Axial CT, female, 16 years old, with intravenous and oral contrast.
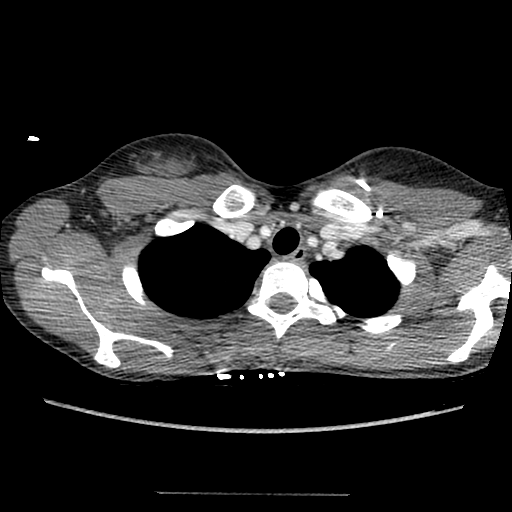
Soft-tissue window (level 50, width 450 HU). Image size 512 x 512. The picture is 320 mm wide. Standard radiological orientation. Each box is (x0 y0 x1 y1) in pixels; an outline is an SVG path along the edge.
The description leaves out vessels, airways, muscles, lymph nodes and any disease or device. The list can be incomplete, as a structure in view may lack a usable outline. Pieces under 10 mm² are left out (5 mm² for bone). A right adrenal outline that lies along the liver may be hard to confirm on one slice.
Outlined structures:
| Label | Position |
|---|---|
| Spinal canal | (270 293 294 312) |
| Right lung | outline M193 226H208L246 250H265L269 254L253 280L247 298L238 307L212 317L181 315L165 309L146 292L140 278V257L153 242L177 236Z |
| Left lung | outline M359 246L375 251L385 261L397 281V294L393 302L376 315H353L345 311L326 294L320 281L310 272V267L315 262L342 260L353 248Z |
| Esophagus | (289 246 306 261) |
| Right breast | outline M170 134L190 135L215 145L227 158L226 168L214 173H199L185 177L124 175L100 179L97 176L100 165L121 148L143 139Z |
| Left breast | outline M384 147L404 148L435 158L452 171L453 178L449 183L442 186L417 187L371 177L360 173L355 168L354 158L356 156L369 150Z |
| Bones | outline M44 267L52 270L66 269L70 272L85 308L91 316L104 327L112 332L159 342L168 346L172 350L171 355L168 357L153 345L121 338L112 342V351L119 360V364L116 367H110L100 363L95 359L100 341L95 327L82 311L77 301L78 298L65 284L57 281L44 280L41 273Z; outline M127 266L133 267L137 273L141 285V297L144 301L143 304L136 301L128 293L123 282L122 273L124 268Z; (155 218 193 235); (213 185 254 217); outline M278 262L295 264L303 271L308 281L310 278L317 281L325 301L312 297L308 291L306 295L316 304L330 308L335 316L334 321L321 323L314 317H302L290 324L283 334L277 337L275 329L268 321L248 310L253 301L257 300L264 272Z with a hole M279 291L287 292L298 303L284 315L277 314L266 305L269 297Z; outline M330 189H338L347 192L361 200L370 209L371 218L366 221L364 225L362 223H355L347 218H342L339 215H328L325 209L314 204V200L320 192Z; (334 307 344 317); (362 315 400 333); (376 210 381 218); (387 254 415 285); outline M490 265L494 266L497 272L509 282L507 296L496 297L489 303L493 319V325L488 330L491 333L483 335L472 346L465 359L451 362L447 358L454 350L466 342L476 319L471 309H457L460 299L471 288L481 282L487 267Z |
| Skin surface | outline M172 133L204 138L223 150L249 175L276 185L301 182L373 148L398 146L429 154L497 189L510 214L511 283L510 299L487 362L474 373L445 379H373L303 371H240L222 377L127 382L95 373L35 336L15 317L1 297L2 220L30 197L83 176L122 146L148 136Z |